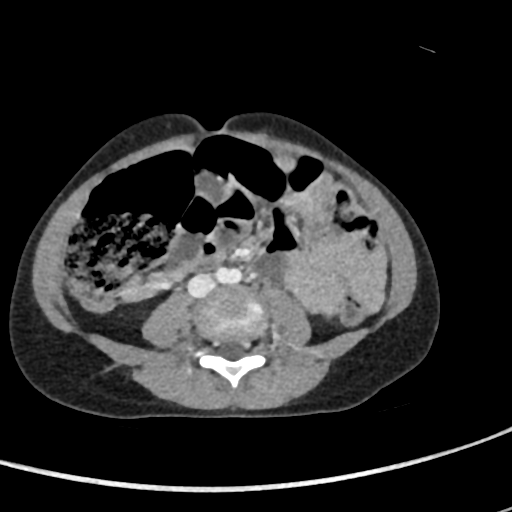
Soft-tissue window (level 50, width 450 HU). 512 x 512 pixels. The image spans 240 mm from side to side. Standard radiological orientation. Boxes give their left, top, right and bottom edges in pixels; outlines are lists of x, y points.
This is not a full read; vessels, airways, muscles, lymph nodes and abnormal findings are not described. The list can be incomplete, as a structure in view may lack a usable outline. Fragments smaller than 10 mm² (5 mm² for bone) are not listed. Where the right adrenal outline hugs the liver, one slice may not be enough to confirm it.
Axial CT image, 5 y, girl, contrast given.
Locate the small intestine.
Outline (216, 133) (232, 134) (298, 154) (294, 166) (285, 175) (289, 190) (295, 194) (303, 194) (324, 174) (332, 173) (365, 204) (375, 217) (366, 227) (365, 247) (373, 251) (381, 246) (385, 253) (385, 298) (380, 310) (368, 315) (363, 298) (346, 287) (337, 313) (327, 318) (322, 313) (306, 311) (290, 294) (257, 273) (253, 265) (270, 237) (272, 210) (276, 206) (282, 208) (287, 225) (297, 240) (304, 224) (301, 214) (292, 212) (279, 202) (264, 199) (254, 203) (252, 234) (237, 243) (222, 263) (196, 269) (179, 281) (164, 272) (180, 224) (197, 193) (193, 151) (202, 138).
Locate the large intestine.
Outline (176, 148) (187, 150) (191, 156) (195, 193) (179, 221) (167, 258) (156, 267) (131, 277) (115, 295) (113, 309) (102, 313) (86, 309) (62, 280) (62, 257) (67, 233) (77, 219) (87, 194) (113, 170); left=288, top=154, right=325, bottom=192; left=339, top=289, right=364, bottom=327; left=367, top=222, right=380, bottom=249.
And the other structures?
- Right kidney: left=135, top=309, right=147, bottom=319
- Bones: outline (198, 352) (202, 352) (203, 355) (219, 356) (232, 362) (237, 361) (246, 356) (252, 355) (260, 355) (265, 360) (262, 365) (252, 368) (242, 375) (238, 380) (237, 385) (234, 387) (226, 377) (213, 368) (206, 368) (202, 366) (199, 361) (201, 357) (199, 355) (196, 355)
- Skin surface: outline (245, 112) (280, 114) (316, 130) (378, 178) (409, 212) (429, 250) (439, 289) (439, 320) (424, 357) (404, 375) (354, 407) (297, 417) (118, 419) (73, 409) (41, 393) (23, 374) (14, 356) (9, 334) (9, 310) (22, 251) (48, 205) (106, 142) (140, 120) (177, 113) (215, 129)